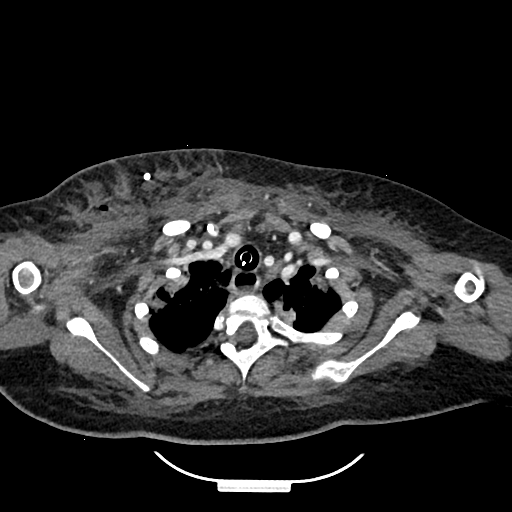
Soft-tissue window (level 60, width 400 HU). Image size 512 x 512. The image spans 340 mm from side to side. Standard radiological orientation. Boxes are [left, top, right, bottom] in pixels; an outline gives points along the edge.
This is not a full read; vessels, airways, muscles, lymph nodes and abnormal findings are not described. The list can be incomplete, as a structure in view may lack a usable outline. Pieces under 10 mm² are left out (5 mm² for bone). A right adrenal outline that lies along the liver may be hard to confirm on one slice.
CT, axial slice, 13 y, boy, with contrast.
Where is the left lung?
Outline 305,265 311,266 315,271 311,278 312,283 325,292 331,289 340,300 338,310 319,329 310,332 300,331 294,327 296,313 292,309 285,310 280,303 276,301 269,302 263,294 264,287 273,280 280,280 287,285 299,269.
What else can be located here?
Spinal canal: [237, 327, 254, 344]
Right lung: outline 194,262 216,262 221,272 228,272 229,277 226,281 215,280 215,286 224,290 227,296 207,336 194,345 188,345 182,351 175,351 155,335 150,326 150,319 167,304 159,296 158,291 162,289 172,298 190,281 192,275 190,266
Esophagus: [232, 271, 259, 293]
Bones: [12, 261, 40, 294]; outline 78,317 84,319 89,324 98,343 132,376 148,387 146,391 142,389 122,371 119,366 91,340 85,336 75,335 68,329 67,323 70,320; [135, 303, 148, 318]; [140, 337, 158, 354]; [163, 220, 189, 235]; [166, 267, 180, 278]; [214, 316, 223, 328]; outline 244,296 255,296 263,301 268,312 258,318 267,320 266,329 272,338 285,343 278,343 257,357 249,366 245,377 241,369 220,348 222,344 230,343 235,350 239,352 249,349 258,341 258,333 254,323 250,319 244,320 232,334 226,332 226,320 231,315 230,305; outline 273,317 276,317 280,321 302,334 313,334 317,332 337,332 341,334 341,336 337,341 331,344 319,344 312,341 301,340 294,341 288,336 277,331 273,327 273,321 270,318; [310, 222, 330, 238]; outline 405,312 410,312 418,318 419,319 417,323 410,328 400,330 387,343 375,350 359,363 343,381 336,381 326,375 318,378 313,377 313,374 315,373 317,368 324,362 330,360 343,363 352,362 373,349 385,337 396,319; [325, 267, 338, 278]; [342, 301, 357, 317]; [454, 272, 483, 302]
Skin surface: outline 184,148 234,150 379,176 423,192 469,220 510,238 511,406 478,403 416,419 344,425 286,441 193,445 144,437 93,437 65,431 28,415 2,397 0,207 41,196 76,172 100,162